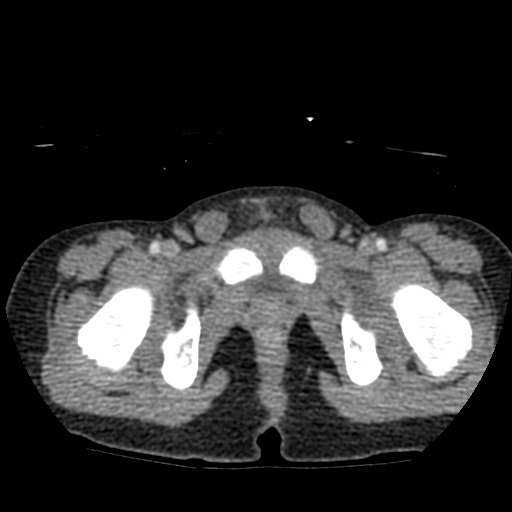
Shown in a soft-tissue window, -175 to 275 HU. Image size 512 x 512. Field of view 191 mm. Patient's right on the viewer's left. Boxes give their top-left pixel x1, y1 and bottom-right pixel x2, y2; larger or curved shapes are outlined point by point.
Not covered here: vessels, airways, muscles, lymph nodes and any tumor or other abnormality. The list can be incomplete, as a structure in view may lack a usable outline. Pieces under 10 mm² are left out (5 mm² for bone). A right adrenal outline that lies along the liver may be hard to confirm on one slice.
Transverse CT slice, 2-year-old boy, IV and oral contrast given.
Anatomy:
| Structure | Location |
|---|---|
| Urinary bladder | x1=254 y1=273 x2=288 y2=293 |
| Gonads (testes) | x1=194 y1=209 x2=227 y2=243; x1=299 y1=204 x2=334 y2=235 |
| Right proximal femur | outline [134, 284, 144, 286, 151, 292, 152, 316, 141, 343, 127, 363, 120, 370, 113, 371, 85, 357, 78, 349, 75, 337, 84, 322, 108, 299, 126, 286] |
| Left proximal femur | outline [408, 283, 420, 285, 436, 294, 460, 313, 471, 327, 470, 351, 457, 365, 441, 376, 431, 374, 422, 363, 405, 338, 392, 309, 392, 292] |
| Other bones | x1=161 y1=309 x2=200 y2=389; x1=217 y1=248 x2=262 y2=284; x1=279 y1=246 x2=317 y2=283; x1=341 y1=313 x2=382 y2=385 |
| Outer skin contour | outline [247, 186, 292, 186, 311, 190, 372, 219, 423, 213, 454, 215, 480, 224, 510, 244, 511, 271, 506, 303, 510, 302, 510, 307, 489, 359, 465, 402, 426, 444, 401, 453, 329, 463, 295, 461, 272, 449, 250, 460, 230, 464, 168, 459, 121, 451, 90, 441, 65, 425, 44, 399, 18, 349, 6, 309, 10, 288, 29, 255, 52, 235, 73, 226, 105, 220, 160, 218, 212, 194] |